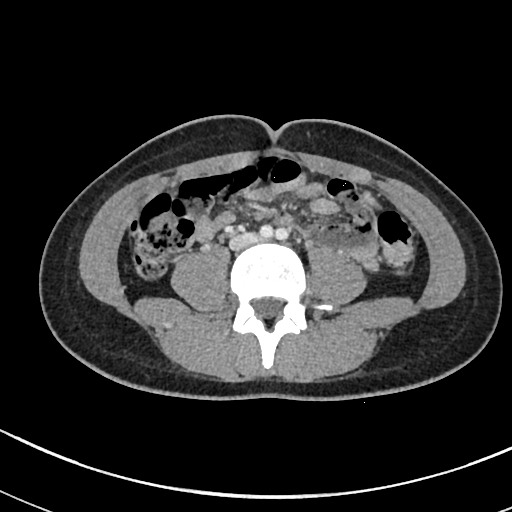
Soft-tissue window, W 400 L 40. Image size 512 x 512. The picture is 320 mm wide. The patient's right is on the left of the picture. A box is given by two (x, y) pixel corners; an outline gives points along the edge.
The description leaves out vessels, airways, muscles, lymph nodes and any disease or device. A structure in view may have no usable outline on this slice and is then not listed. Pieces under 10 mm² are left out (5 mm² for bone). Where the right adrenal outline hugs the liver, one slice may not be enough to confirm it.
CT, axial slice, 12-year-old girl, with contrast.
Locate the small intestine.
Outline (269, 154) (280, 154) (300, 163) (305, 169) (307, 183) (323, 182) (330, 177) (345, 178) (378, 201) (380, 207) (375, 213) (374, 229) (380, 262) (374, 272) (365, 270) (341, 251) (308, 243) (304, 238) (307, 228) (330, 222) (347, 222) (351, 216) (343, 205) (338, 212) (329, 215) (312, 212) (309, 201) (293, 191) (281, 192) (270, 202) (256, 202) (242, 195) (223, 205) (215, 205) (210, 212) (212, 220) (228, 209) (235, 214) (235, 219) (210, 240) (201, 243) (196, 239) (197, 220) (187, 203) (175, 192) (176, 184) (186, 178) (228, 172).
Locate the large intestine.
Outline (163, 191) (171, 192) (188, 207) (196, 223) (195, 237) (185, 251) (176, 252) (169, 258) (169, 267) (163, 275) (153, 281) (146, 281) (136, 273) (132, 265) (128, 245) (128, 225) (151, 197); (376, 209)-(415, 275).
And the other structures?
Bones: outline (258, 244) (277, 244) (289, 248) (299, 259) (305, 277) (305, 288) (299, 295) (299, 303) (304, 307) (306, 327) (296, 334) (288, 332) (279, 339) (273, 363) (268, 368) (262, 363) (257, 336) (233, 328) (240, 300) (231, 288) (232, 268) (242, 252) with a hole (270, 295) (288, 301) (283, 310) (284, 316) (271, 333) (264, 329) (248, 303) (252, 298); (318, 305)-(331, 309)
Skin surface: outline (218, 114) (250, 116) (271, 125) (307, 118) (351, 124) (397, 146) (441, 181) (478, 219) (489, 236) (499, 263) (501, 307) (495, 329) (483, 348) (461, 368) (431, 383) (395, 393) (336, 401) (277, 397) (209, 400) (161, 395) (113, 381) (73, 356) (48, 326) (38, 290) (42, 254) (56, 222) (88, 185) (130, 152) (175, 126)